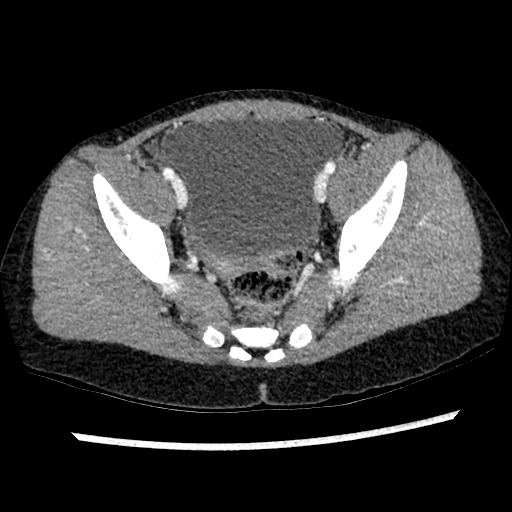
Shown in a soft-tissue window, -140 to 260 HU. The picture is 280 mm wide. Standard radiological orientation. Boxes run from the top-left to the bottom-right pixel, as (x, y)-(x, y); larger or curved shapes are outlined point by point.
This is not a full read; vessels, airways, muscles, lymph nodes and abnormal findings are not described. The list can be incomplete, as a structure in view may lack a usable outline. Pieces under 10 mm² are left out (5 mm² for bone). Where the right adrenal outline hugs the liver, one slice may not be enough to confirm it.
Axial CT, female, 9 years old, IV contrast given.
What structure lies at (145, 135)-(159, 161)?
Small bowel.
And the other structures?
Bladder: outline (243, 115) (259, 118) (324, 116) (341, 128) (343, 147) (320, 168) (313, 182) (313, 195) (320, 214) (315, 246) (299, 246) (250, 262) (220, 263) (204, 257) (192, 243) (186, 224) (187, 189) (179, 174) (164, 160) (160, 143) (165, 131) (175, 124) (198, 119) (219, 121); area 60.5 cm²
Large bowel: outline (300, 248) (305, 248) (309, 252) (309, 257) (300, 267) (293, 290) (284, 302) (264, 308) (255, 308) (237, 298) (224, 285) (228, 278) (250, 266); area 8.9 cm²
Rectum: outline (232, 298) (236, 298) (246, 306) (255, 310) (264, 310) (271, 308) (275, 305) (278, 305) (278, 307) (271, 315) (263, 318) (254, 319) (246, 317) (241, 314) (233, 304); area 1.3 cm²
Bone: outline (97, 173) (108, 182) (133, 212) (154, 223) (161, 230) (169, 258) (166, 276) (156, 281) (148, 278) (114, 241) (97, 203) (93, 187) (93, 177); (203, 326)-(223, 347); (229, 346)-(250, 360); outline (252, 327) (270, 327) (273, 330) (276, 330) (278, 334) (274, 341) (267, 346) (252, 346) (240, 341) (232, 333) (232, 330) (235, 329); (265, 349)-(284, 362); outline (302, 324) (305, 324) (308, 327) (311, 332) (311, 339) (305, 345) (301, 347) (295, 347) (289, 342) (290, 336) (291, 333); outline (402, 160) (406, 164) (406, 180) (402, 205) (393, 227) (357, 274) (342, 278) (339, 274) (339, 244) (344, 224) (371, 199) (394, 165)
Body surface (skin): outline (242, 89) (289, 90) (325, 98) (375, 116) (410, 124) (447, 149) (479, 183) (510, 229) (510, 292) (495, 335) (464, 356) (420, 377) (307, 406) (184, 409) (131, 399) (31, 367) (20, 353) (1, 298) (0, 261) (1, 251) (20, 214) (41, 182) (73, 147) (87, 138) (186, 98)